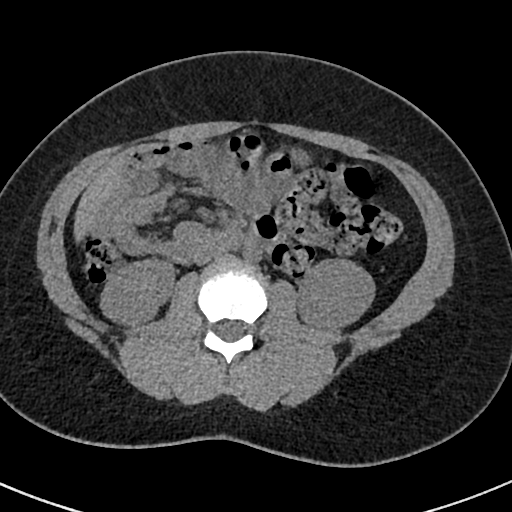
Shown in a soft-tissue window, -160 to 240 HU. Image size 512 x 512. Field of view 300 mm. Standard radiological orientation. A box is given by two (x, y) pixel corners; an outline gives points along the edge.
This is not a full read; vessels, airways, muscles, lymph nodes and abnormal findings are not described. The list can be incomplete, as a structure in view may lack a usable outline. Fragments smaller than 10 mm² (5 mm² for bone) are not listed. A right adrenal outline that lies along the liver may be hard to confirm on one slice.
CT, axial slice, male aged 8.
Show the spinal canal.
At (213, 320)-(245, 341).
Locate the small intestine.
Outline (251, 133) (258, 134) (263, 140) (247, 149) (237, 160) (238, 168) (245, 175) (257, 172) (266, 156) (286, 143) (299, 146) (312, 160) (275, 203) (273, 216) (277, 234) (266, 249) (241, 246) (215, 254) (203, 247) (194, 253) (191, 263) (182, 264) (159, 254) (128, 255) (106, 237) (87, 232) (118, 186) (129, 148) (148, 142) (216, 140); (322, 160)-(384, 214).
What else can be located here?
Liver: outline (119, 155) (123, 156) (124, 164) (115, 187) (89, 224) (83, 236) (80, 239) (76, 239) (73, 223) (80, 201) (86, 189) (98, 172) (109, 161)
Large intestine: (82, 238)-(127, 285); (239, 145)-(263, 173); outline (316, 168) (322, 169) (329, 181) (328, 191) (317, 207) (321, 214) (339, 210) (352, 217) (360, 212) (362, 205) (369, 203) (397, 215) (404, 225) (399, 237) (379, 255) (370, 255) (361, 249) (350, 256) (319, 251) (313, 263) (296, 280) (272, 269) (268, 263) (268, 251) (279, 235) (275, 210) (291, 191) (298, 176)
Right kidney: outline (154, 258) (168, 260) (174, 267) (174, 284) (169, 299) (159, 306) (152, 319) (145, 322) (123, 324) (108, 318) (102, 312) (99, 300) (110, 277) (121, 266)
Left kidney: outline (333, 258) (350, 260) (361, 266) (373, 279) (375, 294) (366, 310) (349, 325) (341, 328) (311, 325) (304, 322) (298, 312) (300, 284) (315, 265) (322, 260)
Skeleton: outline (230, 271) (234, 275) (237, 272) (238, 275) (245, 274) (255, 280) (263, 290) (266, 306) (251, 323) (242, 319) (231, 319) (228, 317) (212, 322) (199, 305) (198, 298) (202, 286) (210, 279) (214, 279) (216, 276) (220, 277); outline (209, 332) (213, 333) (221, 340) (228, 343) (235, 342) (247, 335) (250, 335) (252, 340) (252, 346) (248, 350) (242, 350) (237, 352) (228, 362) (221, 352) (211, 349) (205, 344) (204, 340)
Outer skin contour: outline (229, 50) (264, 50) (308, 56) (343, 66) (377, 82) (411, 102) (438, 124) (482, 181) (510, 236) (511, 367) (510, 374) (484, 410) (448, 440) (398, 461) (366, 467) (317, 465) (219, 439) (118, 449) (79, 443) (50, 433) (1, 402) (1, 185) (53, 128) (111, 85) (164, 62)